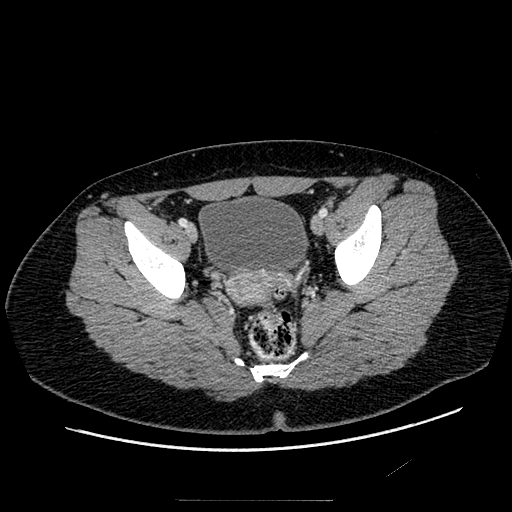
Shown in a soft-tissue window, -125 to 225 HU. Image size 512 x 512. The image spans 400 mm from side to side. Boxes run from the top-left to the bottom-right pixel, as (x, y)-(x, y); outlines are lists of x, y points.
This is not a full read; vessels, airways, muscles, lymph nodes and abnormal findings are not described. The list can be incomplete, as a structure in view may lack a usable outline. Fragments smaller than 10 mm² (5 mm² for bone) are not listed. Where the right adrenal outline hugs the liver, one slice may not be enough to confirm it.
CT, axial slice, female aged 16, with intravenous and oral contrast.
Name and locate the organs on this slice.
- Large bowel: (274, 284)-(287, 299)
- Bladder: outline (247, 196) (282, 202) (299, 216) (306, 245) (296, 266) (286, 271) (261, 268) (232, 270) (210, 260) (199, 222) (200, 210) (208, 204)
- Rectum: (249, 306)-(296, 362)
- Uterus with cervix: (225, 270)-(277, 306)
- Bone: outline (126, 222) (131, 222) (148, 241) (182, 265) (185, 283) (183, 291) (177, 298) (165, 296) (138, 269) (128, 247) (128, 240) (124, 230); (235, 358)-(243, 365); outline (304, 353) (306, 353) (307, 356) (304, 359) (301, 359) (285, 377) (280, 377) (278, 375) (277, 376) (268, 373) (263, 375) (263, 379) (259, 382) (255, 380) (251, 372) (251, 368) (254, 366) (271, 364) (288, 365) (295, 361); outline (373, 205) (379, 209) (381, 214) (381, 240) (378, 254) (373, 265) (361, 280) (355, 284) (347, 284) (339, 274) (334, 253) (338, 245) (359, 228) (369, 208)
- Body surface (skin): outline (256, 140) (318, 140) (379, 150) (438, 172) (465, 190) (493, 224) (511, 255) (509, 296) (485, 365) (471, 375) (447, 383) (423, 398) (375, 419) (324, 431) (283, 433) (275, 430) (253, 437) (190, 435) (136, 425) (71, 403) (38, 385) (18, 349) (8, 318) (6, 298) (20, 263) (50, 223) (83, 190) (103, 178) (185, 150)